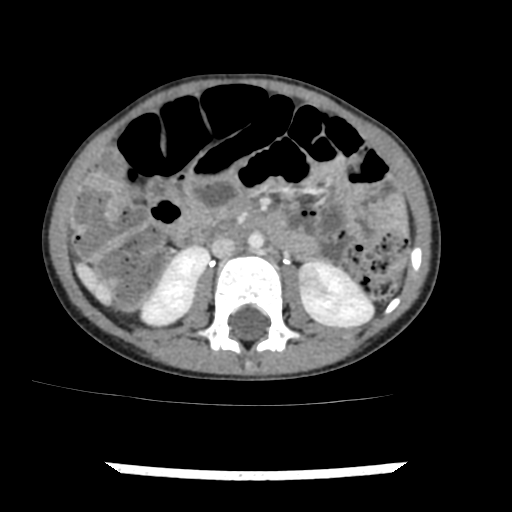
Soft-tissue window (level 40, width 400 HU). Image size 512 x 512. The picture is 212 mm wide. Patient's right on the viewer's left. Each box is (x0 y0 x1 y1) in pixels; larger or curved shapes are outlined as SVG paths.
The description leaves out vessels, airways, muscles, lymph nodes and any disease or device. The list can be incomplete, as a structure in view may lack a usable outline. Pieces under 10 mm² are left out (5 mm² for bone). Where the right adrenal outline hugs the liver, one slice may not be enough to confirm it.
Pediatric CT, axial slice, 3 y, girl, IV contrast given.
On this slice:
Liver: outline M78 262L90 268L104 283L111 294V304L107 305L103 303L83 283L76 271V264Z
Duodenum: (215 220 248 239)
Small intestine: outline M274 91L328 108L348 119L365 135L388 163L399 183L409 219V234L383 229L349 241L338 262L321 257L299 262L271 243L259 227L249 229L244 209L232 218L217 222L213 236L206 244L191 242L176 247L170 242L152 217L150 183L174 178L209 149L243 130L262 112Z
Large intestine: outline M230 83L261 86L268 91V98L249 123L205 149L176 174L145 179L150 217L173 253L144 303L134 311H120L114 305L109 285L75 254L70 242V211L80 182L97 156L110 144L114 145L123 128L139 114L187 94Z; outline M384 231H392L406 236L410 241V249L398 292L387 301H378L371 297L351 276L341 261L344 252L352 242Z
Right kidney: outline M191 245L204 247L210 255V259L197 281L191 307L179 319L168 325L155 327L144 323L139 317L140 311L154 292L174 255Z
Left kidney: outline M313 260L333 262L352 279L375 308L368 321L354 326L336 327L321 324L310 316L300 298L298 272L301 266Z
Bones: outline M249 256L261 258L274 268L280 284L283 324L297 335L289 337L280 351L258 350V344L268 338L271 320L255 303L247 302L238 306L227 318L228 337L238 344L239 351L221 347L215 350L208 336L201 333L206 331L215 319V296L220 273L228 261Z; (388 298 399 311); (411 248 421 269)
Skin surface: outline M200 75H273L313 86L386 127L415 157L429 183L438 213L441 249L437 276L429 297L412 321L372 353L332 371L293 379L225 381L190 378L146 367L112 351L81 328L60 302L44 263L42 229L50 196L63 169L80 145L101 126L151 92Z